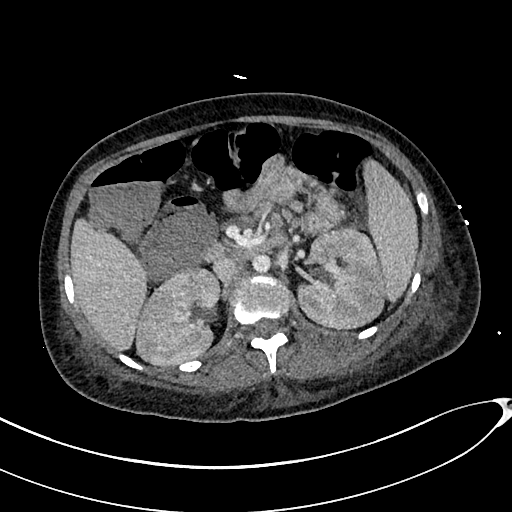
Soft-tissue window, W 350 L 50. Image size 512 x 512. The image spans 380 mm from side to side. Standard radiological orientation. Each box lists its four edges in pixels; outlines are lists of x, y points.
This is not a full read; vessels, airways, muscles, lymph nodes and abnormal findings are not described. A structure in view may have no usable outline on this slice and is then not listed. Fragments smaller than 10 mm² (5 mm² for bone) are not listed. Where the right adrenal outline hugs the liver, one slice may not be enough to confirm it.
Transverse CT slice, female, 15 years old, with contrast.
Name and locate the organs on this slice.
Liver: outline (80, 218) (97, 231) (106, 232) (124, 243) (144, 271) (145, 295) (137, 315) (132, 343) (121, 351) (108, 345) (91, 326) (76, 296) (70, 254) (74, 224). Large intestine: outline (251, 121) (267, 121) (278, 129) (282, 142) (279, 151) (263, 163) (254, 184) (225, 191) (219, 191) (199, 175) (189, 160) (185, 163) (164, 186) (159, 205) (179, 194) (196, 195) (216, 216) (218, 233) (204, 249) (201, 264) (181, 268) (155, 285) (149, 285) (146, 270) (131, 246) (112, 232) (91, 223) (87, 208) (89, 183) (110, 164) (137, 152) (178, 138) (185, 144) (187, 152) (193, 140) (207, 130) (224, 126) (237, 130); outline (311, 129) (346, 130) (364, 137) (372, 144) (375, 156) (367, 156) (362, 160) (359, 189) (356, 192) (349, 193) (331, 187) (292, 164) (289, 154) (293, 140) (299, 133). The right kidney is at outline (192, 267) (208, 270) (219, 284) (216, 303) (209, 308) (196, 306) (189, 314) (192, 320) (203, 321) (213, 334) (213, 339) (209, 347) (194, 360) (167, 366) (148, 363) (136, 350) (136, 330) (142, 308) (164, 281). Duodenum: outline (272, 229) (281, 229) (285, 231) (287, 235) (285, 242) (277, 247) (257, 254) (243, 264) (237, 264) (225, 256) (220, 256) (208, 263) (204, 261) (205, 251) (222, 235) (241, 247) (250, 248) (266, 240). Small intestine: outline (279, 154) (285, 154) (294, 169) (339, 194) (349, 210) (347, 219) (309, 238) (301, 233) (301, 217) (278, 202) (270, 204) (253, 225) (243, 225) (233, 220) (224, 210) (221, 194) (251, 188) (260, 178) (264, 163). Spinal canal at left=254, top=317, right=277, bottom=338. Left kidney at outline (341, 227) (351, 228) (368, 237) (377, 258) (384, 290) (384, 302) (379, 314) (372, 321) (349, 329) (335, 329) (311, 320) (297, 301) (297, 287) (300, 284) (312, 282) (329, 291) (335, 287) (334, 280) (326, 271) (315, 263) (304, 261) (313, 242) (321, 234). Spleen at outline (367, 158) (379, 162) (396, 180) (409, 198) (416, 216) (416, 257) (407, 286) (400, 299) (393, 303) (386, 296) (378, 253) (368, 225) (368, 199) (363, 178) (363, 165). Skeleton: left=64, top=276, right=74, bottom=302; left=120, top=355, right=141, bottom=369; left=180, top=361, right=200, bottom=371; outline (239, 302) (243, 309) (247, 312) (255, 312) (259, 310) (272, 313) (275, 312) (279, 314) (277, 317) (263, 316) (252, 323) (242, 323) (236, 318) (234, 313) (236, 304); outline (277, 333) (282, 333) (287, 340) (280, 345) (275, 352) (275, 370) (273, 372) (270, 369) (269, 362) (265, 352) (261, 348) (255, 348) (251, 344) (251, 341) (254, 338) (262, 338) (266, 340); left=252, top=276, right=275, bottom=285; left=359, top=327, right=376, bottom=338; left=411, top=274, right=419, bottom=291; left=418, top=193, right=427, bottom=212. Outer skin contour: outline (252, 92) (308, 94) (357, 108) (396, 129) (425, 155) (457, 203) (477, 258) (480, 295) (473, 326) (455, 350) (414, 373) (325, 409) (282, 419) (208, 424) (130, 413) (85, 397) (72, 388) (56, 369) (46, 348) (40, 321) (40, 245) (50, 206) (61, 183) (89, 148) (138, 120) (198, 100).